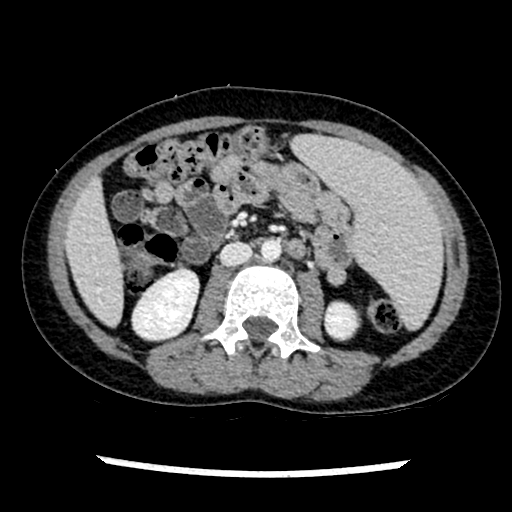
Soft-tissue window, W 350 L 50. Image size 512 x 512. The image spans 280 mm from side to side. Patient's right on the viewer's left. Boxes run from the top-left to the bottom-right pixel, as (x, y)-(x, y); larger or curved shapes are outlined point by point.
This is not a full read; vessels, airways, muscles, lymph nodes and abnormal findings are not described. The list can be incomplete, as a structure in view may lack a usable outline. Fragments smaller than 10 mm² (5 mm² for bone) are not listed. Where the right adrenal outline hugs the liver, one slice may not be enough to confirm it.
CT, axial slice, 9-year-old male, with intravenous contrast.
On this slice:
Liver: outline (95, 175) (100, 181) (122, 287) (121, 317) (114, 327) (99, 319) (83, 299) (65, 247) (65, 233) (72, 210)
Small intestine: outline (230, 154) (244, 165) (261, 160) (281, 165) (298, 162) (347, 205) (351, 213) (353, 260) (343, 284) (332, 285) (316, 264) (314, 229) (297, 221) (275, 200) (237, 208) (231, 215) (219, 247) (200, 264) (180, 261) (180, 241) (170, 232) (149, 227) (138, 219) (120, 222) (113, 216) (110, 202) (119, 190) (141, 184) (151, 188) (160, 180) (179, 185) (190, 178) (203, 176); (282, 237)-(305, 259)
Large intestine: outline (136, 221) (143, 226) (147, 234) (164, 232) (170, 235) (178, 243) (179, 251) (177, 261) (173, 265) (156, 267) (156, 279) (139, 295) (129, 296) (125, 292) (121, 276) (116, 229) (124, 223); outline (249, 123) (263, 126) (270, 136) (266, 153) (252, 162) (244, 163) (234, 153) (228, 153) (209, 169) (192, 174) (177, 183) (160, 177) (151, 185) (146, 177) (131, 177) (124, 170) (125, 156) (148, 142) (177, 136) (193, 138) (207, 130) (231, 133); (367, 296)-(402, 334)
Right kidney: outline (182, 269) (191, 270) (198, 281) (197, 295) (187, 325) (180, 333) (166, 339) (148, 340) (140, 337) (131, 324) (132, 312) (139, 298) (163, 276)
Spleen: outline (302, 134) (349, 140) (378, 150) (404, 166) (430, 197) (441, 226) (442, 268) (431, 308) (415, 329) (406, 325) (388, 291) (354, 254) (355, 216) (351, 206) (293, 150) (292, 139)
Left kidney: (324, 299)-(360, 341)
Bones: outline (255, 266) (276, 268) (291, 279) (298, 296) (297, 328) (302, 336) (319, 347) (317, 351) (299, 347) (282, 357) (280, 347) (269, 340) (279, 326) (264, 313) (250, 314) (242, 322) (247, 337) (234, 343) (233, 353) (228, 353) (217, 338) (205, 337) (215, 331) (225, 318) (225, 306) (232, 282) (240, 272)
Skin surface: outline (229, 85) (328, 94) (374, 108) (418, 138) (462, 187) (491, 239) (499, 269) (501, 301) (497, 325) (486, 351) (452, 387) (405, 409) (341, 417) (297, 413) (258, 403) (204, 407) (162, 405) (137, 400) (98, 385) (66, 363) (42, 337) (24, 294) (22, 244) (32, 208) (50, 178) (84, 144) (132, 112) (179, 94)